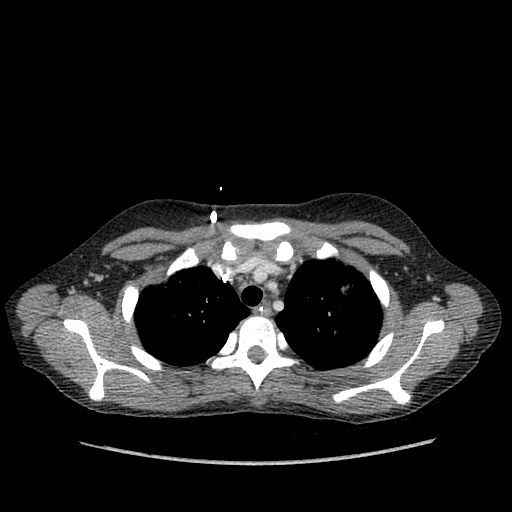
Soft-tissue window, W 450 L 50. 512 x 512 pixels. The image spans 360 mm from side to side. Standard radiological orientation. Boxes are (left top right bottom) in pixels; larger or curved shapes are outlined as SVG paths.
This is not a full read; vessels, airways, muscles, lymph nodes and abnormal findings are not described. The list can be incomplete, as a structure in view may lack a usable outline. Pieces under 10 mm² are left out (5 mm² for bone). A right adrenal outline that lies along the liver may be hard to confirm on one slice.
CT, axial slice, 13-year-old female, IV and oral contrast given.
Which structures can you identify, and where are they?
Vertebral canal at outline M253 346H259L264 350L265 357L262 360L252 361L249 359L247 352L249 348Z. The right lung is at outline M198 266L208 268L237 294L249 286L258 288L261 298L249 307V313L227 335L216 353L191 365L171 364L144 347L134 312L146 288L165 285L176 273Z; area 40.7 cm². Left lung: outline M309 260H333L352 268L367 281L377 298L381 323L375 342L363 357L348 365L325 369L315 367L291 347L276 323V317L284 309L292 278Z with a hole M352 281L354 286L347 296H343L338 289Z; area 41.9 cm². Esophagus at (252 303 271 315). The bone is at outline M66 319H78L86 324L93 347L100 357L118 365L137 369L144 373L148 380L146 381L127 370L109 368L104 372L102 376V385L104 392L103 397L100 399H93L90 397L89 391L94 384L97 376V370L87 350L83 338L78 333L67 330V328L63 324Z; outline M129 287H132L136 290L138 296L130 318L127 321L123 317L121 305L125 290Z; outline M133 346L138 347L155 359L158 363L159 369L153 370L141 363L132 352Z; outline M189 248H191L194 251L198 259L197 263L176 269L171 273H168V268Z; outline M251 317H262L271 322L275 334L281 333L285 341L283 348L277 344L275 346L278 355L293 361L287 366L274 367L266 374L257 388L249 374L239 366L212 367V363L216 358L224 356L221 350L230 334L235 333L237 341L240 336V328Z with a hole M236 341L239 344L238 349L233 355H229Z with a hole M256 344L261 346L267 353V357L260 364L252 363L246 354L248 349Z; outline M227 241L230 242L236 250L235 257L233 259L225 258L222 256L223 247Z; outline M272 222L284 223L289 228V231L278 235L273 239L263 240L259 238L242 237L236 235L231 230V227L233 225H256Z; outline M283 241H286L291 246L292 252L287 259L282 260L278 259L276 254L279 245Z; (316 242 336 255); outline M438 320H441L444 323V328L440 332L430 334L424 340L417 355L418 357L413 360L400 376V386L409 395V399L407 401L404 403H399L384 388H370L351 395L348 398L338 402L334 399L333 397L335 394H338L344 390L372 384L391 377L414 354L420 343L423 334V327L426 322Z; outline M390 333L392 335V340L387 351L378 362L373 365L367 366L366 363L375 346L382 338Z; outline M371 272L375 273L380 277L387 286L389 292V301L387 305L383 303L372 286L369 278Z. The body surface (skin) is at outline M344 192L370 194L398 207L442 256L483 284L499 307V330L474 367L458 383L420 409L402 417L373 423H345L249 411L193 417L112 415L87 409L72 401L24 361L8 318L11 296L25 282L66 256L127 208L155 199L224 205L291 204Z.